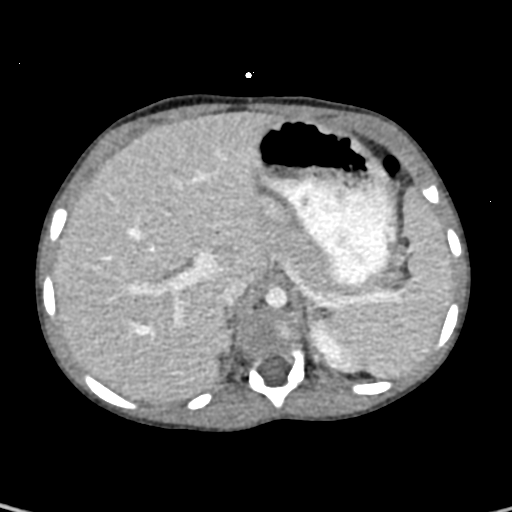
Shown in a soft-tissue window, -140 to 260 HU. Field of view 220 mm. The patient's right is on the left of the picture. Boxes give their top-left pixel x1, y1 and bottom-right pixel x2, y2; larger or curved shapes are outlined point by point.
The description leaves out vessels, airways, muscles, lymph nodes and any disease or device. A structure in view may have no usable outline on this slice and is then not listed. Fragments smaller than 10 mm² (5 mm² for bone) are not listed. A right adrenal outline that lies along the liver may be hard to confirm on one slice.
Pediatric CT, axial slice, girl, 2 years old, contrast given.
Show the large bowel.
At x1=379 y1=151 x2=403 y2=180.
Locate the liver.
Outline [235, 112, 282, 116, 262, 128, 254, 148, 255, 193, 266, 216, 260, 230, 272, 262, 243, 296, 225, 308, 221, 322, 209, 339, 209, 349, 221, 370, 219, 379, 210, 388, 189, 399, 165, 404, 127, 398, 99, 382, 75, 361, 60, 328, 54, 263, 68, 218, 93, 173, 134, 137, 177, 120].
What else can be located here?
- Vertebral canal: x1=257 y1=353 x2=291 y2=386
- Spleen: outline [411, 186, 421, 193, 443, 228, 450, 255, 452, 295, 428, 356, 403, 375, 381, 378, 371, 373, 340, 341, 330, 323, 330, 315, 342, 307, 391, 302, 398, 296, 409, 276, 410, 246, 404, 197]
- Stomach: outline [290, 117, 319, 122, 351, 134, 371, 151, 396, 189, 396, 252, 387, 269, 364, 288, 336, 291, 330, 287, 326, 267, 297, 227, 291, 207, 260, 180, 256, 160, 260, 134, 269, 126]
- Pancreas: outline [267, 221, 279, 222, 287, 226, 310, 246, 326, 274, 326, 283, 323, 287, 314, 289, 298, 278, 290, 262, 266, 239, 263, 231, 263, 224]
- Small bowel: outline [261, 191, 268, 192, 276, 196, 286, 204, 291, 214, 292, 222, 290, 224, 271, 217, 267, 213, 260, 203, 258, 197]
- Right adrenal: x1=222 y1=309 x2=233 y2=324
- Left adrenal: x1=306 y1=303 x2=322 y2=325
- Right kidney: x1=211 y1=324 x2=234 y2=356
- Left kidney: outline [318, 322, 324, 322, 328, 326, 338, 342, 356, 361, 359, 369, 350, 373, 342, 372, 332, 369, 328, 365, 312, 342, 309, 334, 310, 328]
- Bone: x1=43 y1=277 x2=55 y2=315; x1=50 y1=209 x2=66 y2=240; outline [86, 376, 89, 376, 94, 379, 121, 398, 133, 404, 135, 407, 125, 408, 110, 403, 101, 398, 93, 392, 86, 383]; x1=188 y1=394 x2=211 y2=409; outline [295, 350, 298, 350, 303, 357, 303, 378, 295, 387, 287, 393, 282, 403, 278, 407, 265, 394, 256, 391, 250, 386, 249, 373, 253, 369, 262, 378, 263, 383, 267, 387, 273, 388, 284, 386, 288, 382, 288, 375, 295, 361, 295, 357, 292, 353]; x1=353 y1=382 x2=390 y2=394; x1=422 y1=185 x2=438 y2=203; x1=438 y1=304 x2=457 y2=346; x1=447 y1=229 x2=461 y2=256
- Body surface (skin): outline [196, 93, 309, 97, 358, 106, 392, 120, 425, 152, 441, 177, 461, 222, 469, 255, 470, 292, 465, 318, 452, 349, 424, 382, 395, 401, 355, 417, 325, 421, 281, 420, 238, 431, 206, 432, 155, 427, 116, 415, 86, 397, 62, 372, 44, 339, 36, 306, 36, 254, 48, 208, 80, 155, 107, 127, 159, 100]